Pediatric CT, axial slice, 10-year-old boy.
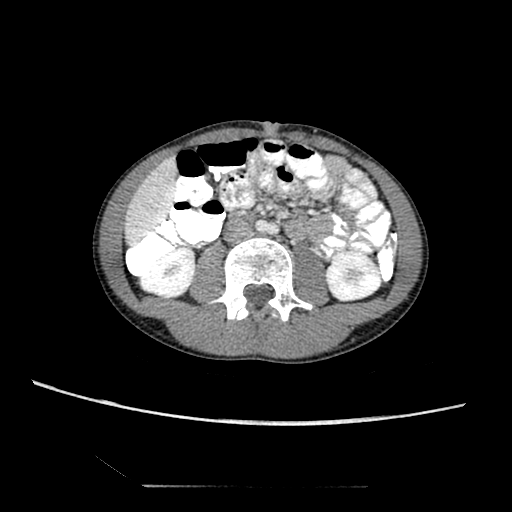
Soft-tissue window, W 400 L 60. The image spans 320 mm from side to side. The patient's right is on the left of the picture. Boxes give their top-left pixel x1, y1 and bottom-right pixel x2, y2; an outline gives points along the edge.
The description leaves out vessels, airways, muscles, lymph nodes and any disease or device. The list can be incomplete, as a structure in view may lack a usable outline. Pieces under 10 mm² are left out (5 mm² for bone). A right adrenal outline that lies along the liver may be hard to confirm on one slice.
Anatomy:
Liver at outline [171, 157, 175, 159, 176, 164, 176, 185, 167, 214, 157, 227, 135, 245, 131, 245, 125, 232, 125, 220, 130, 201, 150, 173, 161, 162]; about 10.5 cm² on this slice. Small intestine: outline [274, 138, 341, 154, 371, 178, 391, 215, 389, 231, 372, 253, 343, 248, 334, 251, 324, 261, 286, 235, 284, 225, 289, 220, 308, 219, 330, 211, 340, 213, 334, 197, 287, 196, 260, 191, 251, 207, 239, 215, 232, 215, 219, 194, 222, 180, 229, 173, 246, 167, 262, 142]; about 44.2 cm² on this slice. The large intestine is at outline [246, 136, 260, 136, 261, 140, 245, 165, 230, 170, 219, 182, 217, 195, 228, 214, 220, 235, 199, 246, 176, 245, 160, 254, 140, 275, 130, 273, 125, 264, 126, 251, 157, 230, 172, 208, 179, 181, 178, 151, 203, 142]; outline [393, 229, 398, 237, 397, 256, 391, 277, 388, 281, 384, 281, 381, 269, 376, 260, 375, 255, 376, 252, 387, 240]; about 30.9 cm² on this slice. The right kidney is at outline [181, 247, 190, 248, 195, 255, 194, 272, 187, 288, 176, 297, 163, 297, 145, 290, 141, 284, 144, 273, 162, 255]; about 7.8 cm² on this slice. The left kidney is at outline [346, 250, 358, 251, 365, 254, 378, 269, 381, 280, 377, 289, 372, 293, 357, 299, 344, 301, 338, 299, 331, 292, 326, 279, 326, 271, 334, 254]; about 8.6 cm² on this slice. Skeleton: outline [253, 238, 266, 238, 284, 247, 292, 262, 293, 292, 300, 300, 311, 304, 311, 309, 296, 305, 289, 311, 287, 319, 282, 320, 279, 312, 268, 303, 275, 296, 275, 290, 266, 282, 248, 283, 244, 286, 242, 292, 246, 299, 244, 307, 248, 313, 239, 320, 229, 319, 226, 305, 222, 301, 214, 301, 226, 288, 224, 267, 228, 254, 238, 244]. Outer skin contour: outline [232, 120, 303, 124, 331, 132, 374, 158, 406, 190, 425, 228, 429, 253, 427, 272, 410, 308, 381, 335, 341, 355, 310, 363, 205, 359, 183, 353, 150, 337, 133, 325, 108, 298, 94, 266, 92, 240, 98, 212, 112, 186, 136, 161, 152, 150, 205, 126].